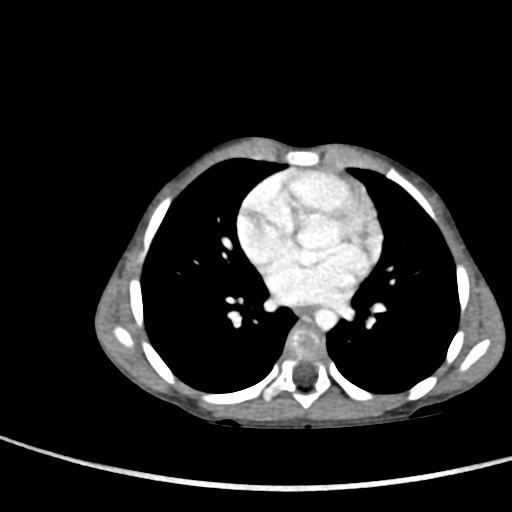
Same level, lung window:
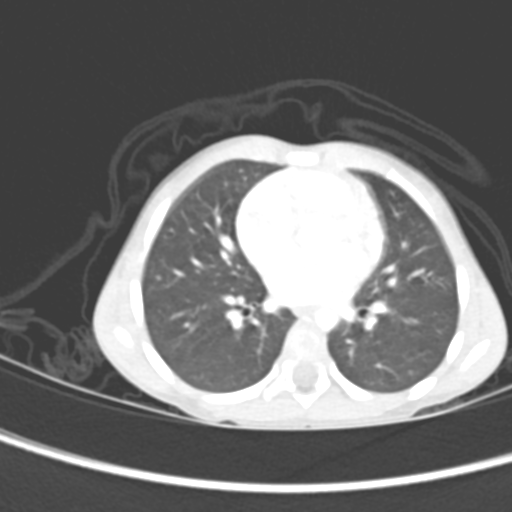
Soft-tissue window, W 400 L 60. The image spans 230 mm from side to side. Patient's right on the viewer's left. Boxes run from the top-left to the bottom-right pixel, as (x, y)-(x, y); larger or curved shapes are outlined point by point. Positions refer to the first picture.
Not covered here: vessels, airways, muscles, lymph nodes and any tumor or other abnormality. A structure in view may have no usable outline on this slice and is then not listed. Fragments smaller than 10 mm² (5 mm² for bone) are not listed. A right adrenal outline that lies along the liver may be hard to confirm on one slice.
Axial CT, girl, 4 years old, with contrast.
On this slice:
Spinal canal: (293, 363)-(316, 387)
Right lung: outline (229, 160) (252, 160) (280, 166) (261, 178) (239, 202) (235, 214) (235, 237) (239, 249) (267, 291) (261, 309) (266, 314) (276, 314) (281, 308) (286, 308) (295, 320) (265, 376) (234, 391) (205, 391) (181, 379) (152, 343) (144, 318) (142, 275) (154, 239) (176, 199) (205, 172) with a hole (220, 233) (228, 235) (236, 248) (228, 254) (229, 265) (219, 254) (223, 248) (219, 243) with a hole (225, 295) (242, 295) (254, 310) (230, 306) (222, 299) with a hole (233, 308) (238, 308) (244, 316) (244, 324) (239, 330) (235, 330) (225, 316); 43.5 cm²
Left lung: outline (357, 170) (374, 172) (392, 182) (427, 215) (437, 229) (455, 270) (459, 305) (457, 326) (441, 362) (410, 387) (390, 393) (371, 391) (353, 383) (342, 374) (328, 350) (328, 334) (342, 321) (348, 324) (361, 322) (366, 330) (371, 330) (378, 321) (377, 316) (390, 310) (384, 301) (378, 299) (367, 307) (364, 317) (359, 317) (354, 305) (354, 297) (382, 259) (386, 241) (380, 210) (366, 183) (354, 174); 32.9 cm²
Heart: outline (294, 167) (332, 169) (351, 176) (366, 191) (381, 230) (382, 243) (375, 262) (353, 293) (338, 305) (291, 303) (276, 296) (238, 237) (237, 217) (246, 197) (270, 176); 31.4 cm²
Esophagus: (294, 306)-(311, 315)
Bones: (115, 327)-(132, 346); (130, 280)-(142, 324); outline (166, 199) (169, 200) (167, 209) (153, 234) (145, 253) (142, 256) (145, 250) (144, 237) (151, 217) (158, 206); (143, 343)-(173, 383); outline (276, 365) (278, 370) (277, 374) (261, 389) (255, 397) (230, 404) (212, 403) (204, 399) (204, 397) (208, 395) (227, 394) (249, 388) (262, 381); outline (287, 360) (295, 362) (292, 366) (291, 374) (292, 382) (295, 387) (293, 391) (279, 389) (276, 387) (273, 390) (274, 392) (268, 399) (266, 399) (265, 391) (275, 382) (281, 374) (282, 365); (287, 152)-(317, 165); outline (320, 365) (323, 366) (325, 370) (329, 381) (329, 385) (305, 408) (295, 398) (294, 394) (309, 395) (317, 391) (315, 385) (318, 380); outline (331, 363) (333, 363) (337, 371) (346, 380) (368, 393) (371, 397) (363, 400) (355, 399) (352, 397) (330, 373); outline (390, 170) (393, 170) (412, 185) (422, 195) (430, 206) (433, 212) (433, 216) (403, 186) (387, 176); (409, 377)-(436, 399); (447, 332)-(463, 362); (457, 267)-(469, 309); (461, 340)-(489, 370)
Skin surface: outline (253, 137) (300, 146) (343, 143) (368, 148) (407, 167) (436, 191) (487, 282) (507, 329) (505, 349) (497, 364) (481, 381) (451, 399) (396, 421) (349, 427) (274, 429) (200, 419) (140, 388) (114, 365) (97, 337) (96, 311) (104, 287) (150, 201) (175, 173) (201, 154) (226, 142)